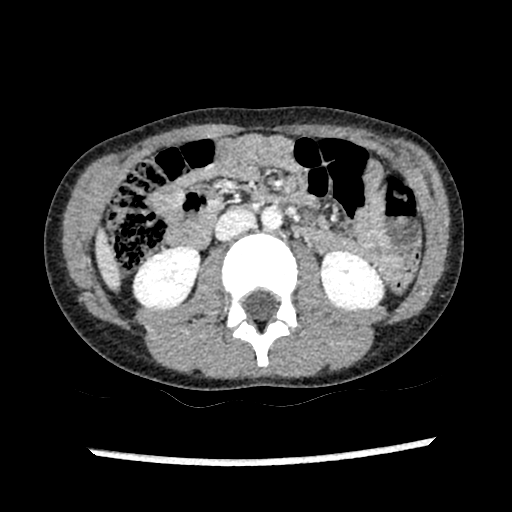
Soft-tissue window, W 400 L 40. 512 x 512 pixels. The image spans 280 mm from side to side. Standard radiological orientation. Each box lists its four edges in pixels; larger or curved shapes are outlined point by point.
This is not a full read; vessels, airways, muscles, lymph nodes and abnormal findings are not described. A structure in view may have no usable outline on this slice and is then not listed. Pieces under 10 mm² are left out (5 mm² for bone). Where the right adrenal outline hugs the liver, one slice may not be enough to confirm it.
Transverse CT slice, 9-year-old boy, with intravenous contrast.
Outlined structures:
Liver: outline (99, 229) (103, 233) (103, 237) (111, 253) (117, 270) (118, 286) (116, 289) (113, 289) (106, 282) (98, 265) (95, 250) (95, 236)
Small intestine: outline (247, 132) (263, 135) (278, 132) (292, 138) (326, 135) (355, 142) (373, 152) (406, 181) (416, 195) (421, 240) (409, 265) (385, 284) (370, 263) (347, 249) (331, 249) (322, 254) (311, 250) (291, 228) (302, 219) (291, 203) (260, 201) (240, 192) (230, 193) (225, 198) (224, 209) (216, 220) (206, 249) (199, 250) (188, 244) (166, 245) (170, 224) (148, 204) (147, 199) (192, 172) (211, 167) (217, 158) (219, 138)
Large intestine: outline (206, 137) (215, 141) (213, 162) (190, 171) (146, 198) (146, 204) (167, 223) (167, 233) (158, 251) (148, 256) (133, 273) (122, 277) (103, 225) (103, 212) (109, 198) (128, 171) (151, 153) (165, 146); outline (419, 246) (421, 246) (422, 257) (417, 271) (405, 294) (402, 296) (396, 296) (391, 292) (390, 284) (399, 274) (412, 263) (416, 250)
Right kidney: outline (177, 247) (191, 247) (199, 255) (197, 274) (188, 294) (180, 304) (169, 309) (157, 310) (143, 306) (133, 292) (134, 279) (139, 269) (153, 255)
Left kidney: outline (333, 251) (349, 252) (373, 268) (384, 289) (381, 299) (375, 305) (365, 308) (344, 308) (335, 304) (327, 296) (320, 273) (323, 257)
Skeleton: outline (258, 233) (282, 241) (295, 259) (297, 270) (296, 283) (290, 293) (297, 324) (287, 328) (288, 335) (277, 337) (271, 343) (265, 366) (258, 365) (255, 350) (248, 341) (233, 336) (240, 325) (238, 323) (230, 327) (227, 324) (233, 298) (222, 281) (223, 262) (230, 248) (241, 238) with a hole (257, 286) (271, 290) (282, 301) (276, 315) (278, 319) (262, 335) (242, 320) (246, 315) (238, 303) (243, 295)
Outer skin contour: outline (286, 106) (334, 108) (396, 124) (421, 136) (442, 158) (461, 203) (463, 254) (454, 291) (438, 319) (396, 360) (357, 379) (327, 387) (263, 386) (224, 391) (183, 389) (141, 377) (105, 359) (69, 323) (54, 297) (46, 271) (46, 219) (54, 194) (67, 171) (100, 142) (168, 116) (213, 107)